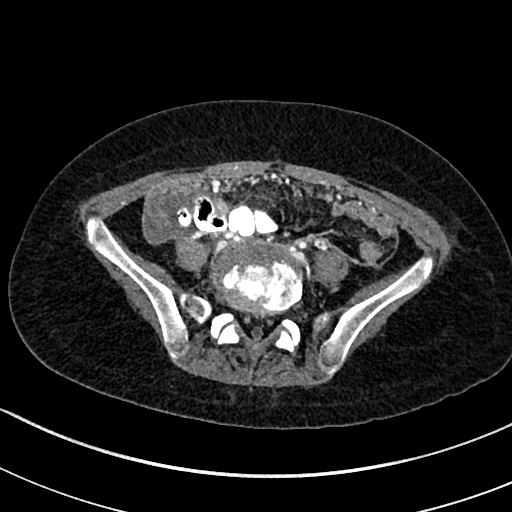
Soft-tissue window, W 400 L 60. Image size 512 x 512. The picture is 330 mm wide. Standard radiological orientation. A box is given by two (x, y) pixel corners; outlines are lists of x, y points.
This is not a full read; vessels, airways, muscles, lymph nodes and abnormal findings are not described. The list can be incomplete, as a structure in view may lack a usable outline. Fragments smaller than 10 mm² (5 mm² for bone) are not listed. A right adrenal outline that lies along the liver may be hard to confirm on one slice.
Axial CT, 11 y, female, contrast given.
Structures:
Small intestine: outline (197, 196) (208, 196) (222, 200) (230, 209) (245, 205) (252, 210) (260, 210) (265, 212) (278, 228) (270, 233) (255, 232) (251, 235) (239, 235) (229, 230) (203, 232) (195, 226) (193, 220) (187, 226) (182, 226) (176, 218) (176, 212) (181, 207) (192, 210) (193, 199); 10.8 cm². The large intestine is at (358, 241)-(383, 261); 1.7 cm². The bones are at outline (92, 218) (101, 221) (116, 243) (136, 265) (170, 290) (187, 332) (188, 344) (183, 357) (175, 360) (169, 355) (158, 315) (147, 293) (129, 274) (102, 254) (96, 245) (89, 240) (87, 225); (181, 292)-(210, 322); (211, 313)-(238, 343); (223, 263)-(302, 310); (276, 319)-(299, 351); (313, 314)-(327, 331); outline (426, 259) (431, 260) (431, 268) (423, 283) (377, 311) (357, 333) (339, 368) (327, 374) (323, 373) (318, 366) (317, 355) (324, 342) (334, 332) (341, 317) (350, 308) (384, 290) (418, 262). The skin surface is at outline (214, 100) (309, 102) (360, 112) (401, 128) (449, 162) (483, 200) (510, 244) (510, 363) (464, 393) (409, 415) (357, 427) (283, 430) (228, 427) (152, 411) (91, 391) (44, 366) (20, 337) (8, 301) (8, 278) (14, 252) (41, 194) (70, 161) (117, 128) (162, 110).